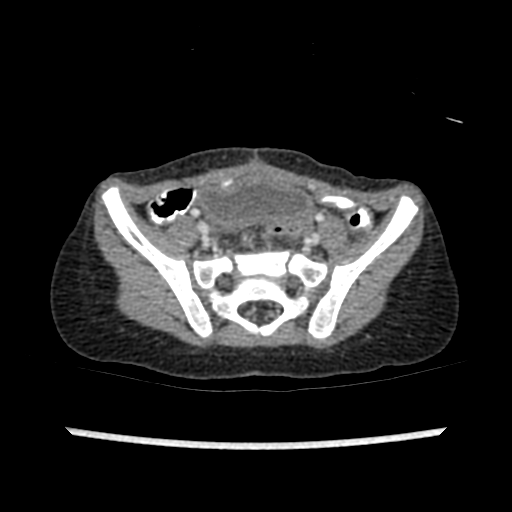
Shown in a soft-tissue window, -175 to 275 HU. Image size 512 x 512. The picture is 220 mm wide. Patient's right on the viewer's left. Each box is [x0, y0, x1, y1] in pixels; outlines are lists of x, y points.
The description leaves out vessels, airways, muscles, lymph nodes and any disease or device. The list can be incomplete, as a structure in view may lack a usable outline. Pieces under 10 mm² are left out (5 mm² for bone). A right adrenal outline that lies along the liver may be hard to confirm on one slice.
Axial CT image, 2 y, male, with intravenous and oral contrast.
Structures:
| Structure | Location |
|---|---|
| Small intestine | [145, 185, 196, 225]; [221, 178, 233, 186]; 2.8 cm² |
| Large intestine | outline 315,193 337,194 362,202 370,209 373,215 373,226 365,232 354,234 350,231 344,217 338,209 316,204 312,211 311,224 301,235 278,234 270,237 266,235 265,228 271,222 302,221 309,211 312,196; 3.8 cm² |
| Urinary bladder | outline 262,180 272,180 287,188 303,192 309,200 305,215 298,219 264,217 244,223 226,224 215,220 198,200 198,195 206,187 226,193; 6.6 cm² |
| Bones | outline 111,187 118,189 127,213 143,236 163,254 184,261 191,288 209,318 211,332 207,336 203,337 192,327 176,295 157,268 116,227 102,198 102,195; [193, 256, 232, 288]; outline 248,278 263,278 275,283 291,300 297,300 304,296 307,300 307,306 295,317 282,322 268,335 251,332 239,323 219,314 213,308 210,297 213,291 222,297 230,295 239,284 with a hole 260,298 272,299 279,302 283,306 284,311 270,324 258,328 240,317 236,312 236,308 246,300; [234, 251, 289, 277]; outline 295,254 301,254 313,262 321,263 326,266 326,274 317,285 306,289 306,286 302,279 298,275 291,273 288,270 288,264; outline 402,196 408,197 417,207 417,211 404,230 360,272 351,284 341,303 329,335 323,338 314,337 308,330 310,320 320,300 330,289 334,268 337,265 345,265 355,261 373,245 391,221 |
| Skin surface | outline 232,146 294,150 357,174 402,180 415,186 435,214 458,290 457,322 446,345 432,357 418,363 312,380 188,380 139,367 96,361 73,350 54,322 50,290 58,254 93,190 105,179 121,172 156,166 202,150 |